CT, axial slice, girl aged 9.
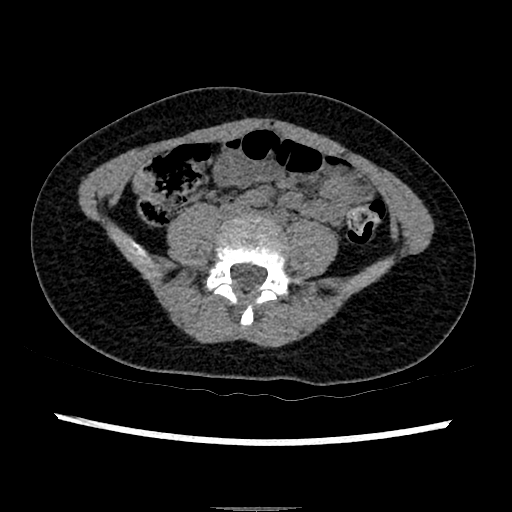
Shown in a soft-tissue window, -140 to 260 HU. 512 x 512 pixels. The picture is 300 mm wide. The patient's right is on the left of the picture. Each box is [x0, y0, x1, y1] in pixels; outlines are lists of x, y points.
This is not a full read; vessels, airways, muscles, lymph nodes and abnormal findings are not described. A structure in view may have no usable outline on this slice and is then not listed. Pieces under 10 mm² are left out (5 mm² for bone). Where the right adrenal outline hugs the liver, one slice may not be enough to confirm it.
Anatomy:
- Small intestine: outline 260,127 346,159 369,182 372,196 349,206 336,226 289,209 274,197 255,204 238,202 242,194 262,184 258,182 244,187 219,185 212,179 214,163 226,140
- Large intestine: outline 194,141 207,142 212,149 210,159 201,165 204,174 202,182 190,194 187,204 168,224 158,227 146,223 136,209 137,197 132,189 135,173 145,162 172,146; [346, 197, 387, 245]
- Bones: outline 219,247 229,247 232,249 242,247 254,250 256,248 266,248 271,252 276,252 283,259 281,269 288,279 285,292 282,294 277,293 275,295 276,298 273,300 259,303 257,300 263,291 260,288 266,280 268,271 261,265 251,261 243,261 234,263 229,268 231,283 228,285 236,298 235,302 221,294 215,293 214,287 208,287 207,280 211,274 211,270 221,261 217,251; [241, 306, 252, 325]
- Skin surface: outline 214,86 262,92 307,92 345,102 392,130 448,184 469,222 475,250 475,272 462,314 443,341 423,360 386,377 336,386 154,373 106,357 77,338 60,321 38,281 30,242 32,215 46,178 75,145 111,122 162,98